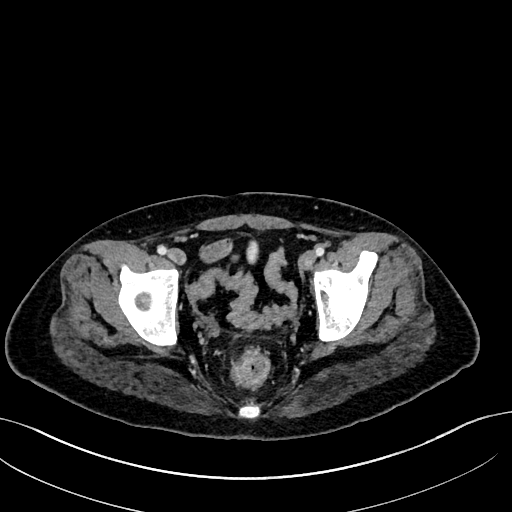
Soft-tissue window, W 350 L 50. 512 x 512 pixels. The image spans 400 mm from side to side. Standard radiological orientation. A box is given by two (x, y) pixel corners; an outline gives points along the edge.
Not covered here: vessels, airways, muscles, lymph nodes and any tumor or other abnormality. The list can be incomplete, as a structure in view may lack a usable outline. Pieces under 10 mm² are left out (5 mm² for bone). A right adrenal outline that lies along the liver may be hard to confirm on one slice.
Pediatric CT, axial slice, 16-year-old male, contrast given.
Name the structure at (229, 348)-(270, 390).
Rectum.
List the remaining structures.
Large intestine: outline (279, 246) (284, 249) (286, 262) (285, 267) (280, 269) (281, 277) (286, 281) (293, 281) (298, 291) (297, 313) (293, 318) (284, 320) (280, 326) (272, 325) (269, 329) (235, 327) (226, 315) (232, 310) (229, 303) (238, 294) (232, 289) (226, 289) (216, 279) (214, 292) (211, 295) (191, 304) (189, 302) (185, 286) (195, 282) (206, 269) (218, 266) (224, 268) (230, 275) (242, 269) (245, 273) (250, 271) (259, 287) (250, 306) (253, 311) (260, 313) (264, 306) (274, 304) (289, 305) (291, 302) (288, 296) (270, 287) (263, 275) (269, 254) (276, 251)
Small intestine: (198, 238)-(233, 263); (230, 253)-(240, 262); (245, 238)-(259, 264)
Bones: outline (123, 266) (134, 273) (145, 273) (158, 269) (177, 271) (177, 298) (174, 312) (176, 340) (174, 343) (167, 345) (152, 343) (144, 339) (129, 322) (118, 302) (122, 286) (120, 273) with a hole (141, 291) (148, 292) (152, 299) (150, 309) (144, 312) (135, 306) (133, 299); (240, 407)-(257, 417); outline (364, 250) (374, 252) (377, 259) (368, 279) (366, 300) (360, 318) (343, 337) (335, 340) (322, 340) (319, 336) (319, 314) (314, 275) (316, 272) (331, 269) (349, 273) (357, 265) (359, 256)
Skin surface: outline (243, 192) (284, 192) (327, 198) (376, 214) (400, 228) (429, 255) (469, 310) (479, 335) (479, 348) (474, 360) (446, 381) (374, 419) (332, 433) (289, 441) (208, 439) (136, 427) (89, 411) (21, 377) (10, 366) (4, 352) (4, 337) (18, 305) (38, 277) (81, 236) (111, 218) (157, 202) (198, 194) (229, 196)